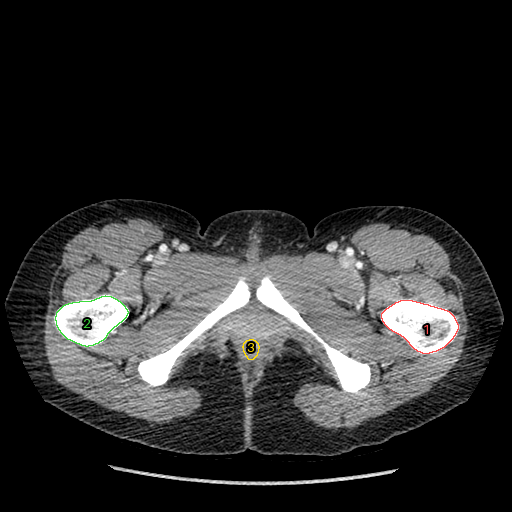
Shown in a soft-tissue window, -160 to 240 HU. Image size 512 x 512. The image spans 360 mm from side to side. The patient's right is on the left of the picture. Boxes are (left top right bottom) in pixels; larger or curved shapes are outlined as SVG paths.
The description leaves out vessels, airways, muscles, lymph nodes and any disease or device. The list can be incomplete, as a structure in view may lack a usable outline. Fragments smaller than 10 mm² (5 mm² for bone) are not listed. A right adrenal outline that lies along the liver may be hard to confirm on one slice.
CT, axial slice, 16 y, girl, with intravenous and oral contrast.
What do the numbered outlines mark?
1: upper left femur
2: upper right femur
3: rectum
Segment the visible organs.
[{"structure": "upper right femur", "location": ["outline M105 295L120 301L128 313L103 340L93 345L85 346L67 339L60 332L56 325L55 316L56 312L63 305L72 302L90 301Z"]},
{"structure": "rectum", "location": ["(242 339 259 359)"]},
{"structure": "upper left femur", "location": ["outline M400 300H412L449 311L458 324V329L453 338L444 347L429 353H422L414 349L402 336L389 329L381 318V313L386 308Z"]},
{"structure": "remaining bones", "location": ["outline M241 280L246 284L249 292L247 302L241 307L222 316L194 339L177 357L167 379L163 383L151 385L145 381L138 370L140 363L167 351L183 339L225 300Z", "outline M266 277L279 291L283 298L297 311L300 317L310 328V331L304 329L295 322L291 321L284 315L265 305L259 300L256 292L261 285L262 280Z", "outline M325 344L332 348L340 350L349 358L360 363L366 364L369 367L368 383L357 392L346 391L342 387L334 367L328 357Z"]},
{"structure": "body surface (skin)", "location": ["outline M124 198L167 204L187 212L203 224L239 210L285 212L309 226L336 212L363 206H404L433 214L468 242L491 281L501 307V325L491 354L469 395L447 413L386 442L339 455H265L251 451L229 455H190L109 435L71 417L45 399L14 339L6 298L28 250L51 225L87 205Z"]}]